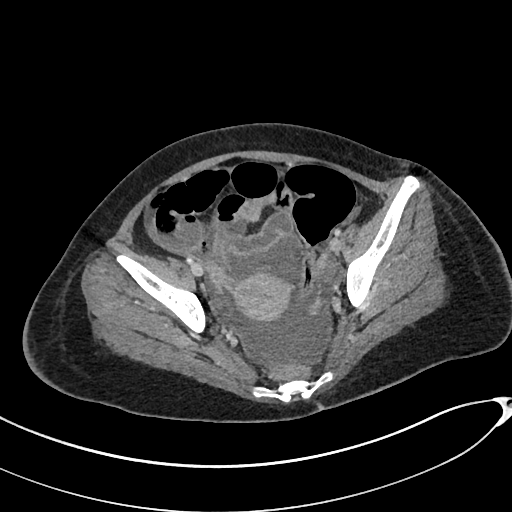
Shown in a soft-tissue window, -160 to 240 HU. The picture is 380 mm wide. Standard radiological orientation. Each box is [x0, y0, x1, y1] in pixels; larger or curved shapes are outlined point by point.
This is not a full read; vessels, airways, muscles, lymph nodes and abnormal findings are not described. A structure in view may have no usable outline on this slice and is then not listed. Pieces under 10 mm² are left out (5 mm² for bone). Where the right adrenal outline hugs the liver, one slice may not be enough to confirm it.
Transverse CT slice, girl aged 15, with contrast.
On this slice:
Small intestine: outline 247,159 265,160 279,167 280,178 292,196 289,207 291,223 303,247 295,280 265,269 253,270 233,282 230,295 225,299 213,288 197,260 172,253 146,235 142,225 143,211 149,199 169,184 212,166 233,166. The large intestine is at outline 308,162 329,166 349,176 357,188 359,205 355,218 335,227 328,240 316,252 313,290 310,295 305,295 301,288 304,244 291,217 293,194 281,176 287,167. The rectum is at [268, 362, 312, 381]. The uterus and cervix are at [232, 271, 292, 321]. Skeleton: outline 122,255 137,262 162,281 194,294 201,305 205,317 203,329 201,331 193,330 168,307 149,294 118,261 117,258; outline 327,373 331,375 330,379 324,385 317,387 308,397 304,397 302,393 298,390 293,392 287,401 268,395 257,396 254,393 254,390 256,388 265,388 268,390 273,390 279,388 284,384 297,380 302,380 305,382 315,382; outline 409,176 415,178 419,185 405,203 392,240 375,269 367,295 360,305 355,306 350,301 346,286 348,267 370,247 394,198 405,179. Outer skin contour: outline 253,123 292,124 322,130 409,160 432,172 474,212 510,267 510,336 489,351 446,361 366,397 299,419 271,423 182,421 136,415 102,403 77,399 43,381 26,360 22,340 24,325 40,289 89,215 124,177 162,148 202,132.